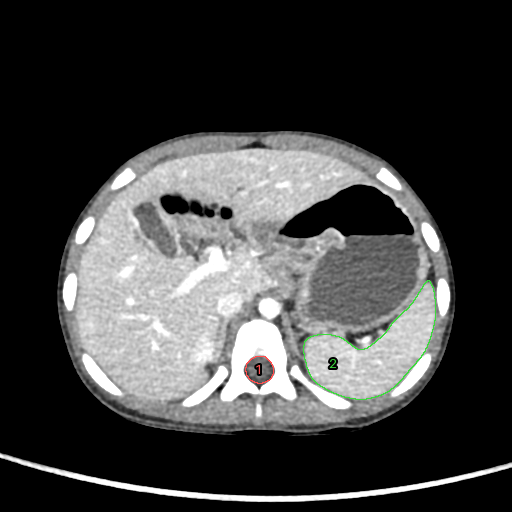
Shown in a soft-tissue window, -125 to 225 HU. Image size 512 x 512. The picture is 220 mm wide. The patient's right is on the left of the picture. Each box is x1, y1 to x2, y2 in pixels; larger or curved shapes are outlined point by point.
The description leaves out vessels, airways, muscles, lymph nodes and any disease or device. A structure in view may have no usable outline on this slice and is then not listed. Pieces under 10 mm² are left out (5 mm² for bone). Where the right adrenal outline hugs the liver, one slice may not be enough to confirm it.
Axial CT image, girl aged 5, contrast given.
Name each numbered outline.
1: spinal canal
2: spleen
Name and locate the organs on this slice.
| Label | Position |
|---|---|
| Liver | outline [250, 148, 325, 153, 356, 166, 366, 176, 342, 183, 270, 220, 254, 220, 224, 201, 184, 189, 159, 189, 134, 200, 127, 209, 129, 224, 162, 259, 168, 262, 190, 259, 207, 270, 216, 271, 227, 267, 234, 253, 242, 248, 258, 259, 276, 283, 245, 302, 237, 291, 227, 292, 218, 299, 216, 307, 220, 317, 214, 334, 198, 342, 188, 357, 194, 367, 209, 373, 204, 384, 168, 401, 136, 399, 121, 389, 94, 361, 80, 337, 76, 304, 80, 269, 88, 240, 113, 199, 152, 167, 179, 156] |
| Gallbladder | outline [139, 200, 151, 200, 154, 202, 173, 228, 179, 238, 183, 251, 183, 255, 179, 259, 170, 260, 162, 256, 133, 224, 130, 219, 130, 208] |
| Duodenum | outline [165, 190, 189, 192, 230, 206, 253, 222, 250, 232, 257, 247, 197, 237, 178, 231, 153, 195, 155, 192] |
| Right kidney | x1=190 y1=340 x2=213 y2=367 |
| Right adrenal gland | x1=213 y1=317 x2=229 y2=362 |
| Spinal canal | x1=245 y1=356 x2=273 y2=383 |
| Stomach | outline [360, 180, 381, 184, 409, 211, 423, 241, 427, 272, 411, 299, 388, 319, 359, 330, 329, 329, 314, 324, 300, 312, 300, 291, 308, 256, 302, 251, 261, 244, 255, 239, 252, 229, 257, 222, 279, 220] |
| Large intestine | x1=262 y1=249 x2=305 y2=297 |
| Left adrenal gland | x1=288 y1=322 x2=301 y2=358 |
| Spleen | outline [427, 280, 433, 287, 435, 298, 431, 336, 421, 357, 393, 388, 375, 397, 355, 399, 333, 393, 311, 378, 303, 353, 304, 341, 308, 337, 331, 334, 358, 349, 366, 348, 409, 306] |
| Skeleton | x1=63 y1=273 x2=77 y2=309; x1=75 y1=217 x2=94 y2=243; outline [84, 354, 87, 354, 92, 359, 107, 378, 121, 392, 120, 395, 116, 395, 109, 392, 94, 380, 86, 369, 82, 360]; x1=111 y1=168 x2=135 y2=189; outline [220, 366, 223, 366, 227, 370, 227, 375, 223, 380, 206, 398, 199, 403, 191, 406, 185, 406, 183, 402, 205, 385, 214, 376]; outline [254, 319, 261, 319, 273, 324, 281, 336, 286, 354, 285, 370, 295, 391, 293, 399, 285, 398, 274, 391, 265, 394, 245, 391, 230, 401, 221, 398, 222, 390, 232, 372, 231, 354, 238, 330, 243, 324] with a hole [257, 352, 264, 355, 275, 368, 272, 378, 259, 390, 243, 373, 244, 365]; outline [295, 365, 298, 367, 302, 375, 310, 383, 344, 399, 350, 404, 346, 408, 334, 408, 324, 403, 304, 383, 290, 373, 292, 367]; x1=377 y1=168 x2=401 y2=189; outline [425, 354, 429, 354, 430, 361, 423, 374, 411, 387, 393, 396, 392, 392, 405, 379, 413, 367]; x1=421 y1=222 x2=439 y2=251; x1=436 y1=279 x2=449 y2=315 |
| Outer skin contour | outline [272, 130, 316, 132, 364, 148, 391, 165, 426, 207, 445, 241, 455, 286, 453, 322, 435, 372, 403, 408, 373, 425, 355, 430, 315, 435, 267, 431, 195, 433, 151, 427, 117, 415, 100, 402, 81, 380, 60, 326, 58, 273, 62, 253, 76, 219, 100, 186, 122, 164, 155, 144, 197, 132] |